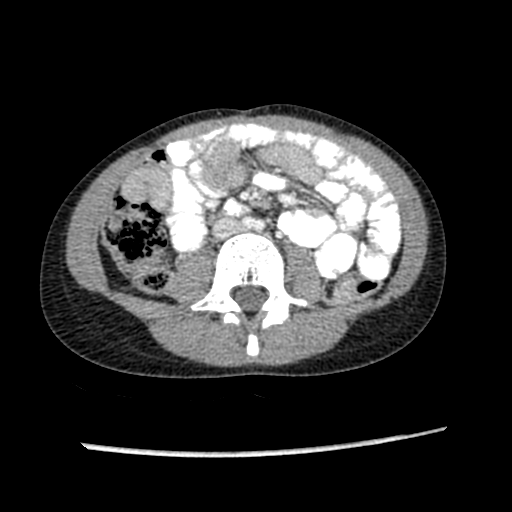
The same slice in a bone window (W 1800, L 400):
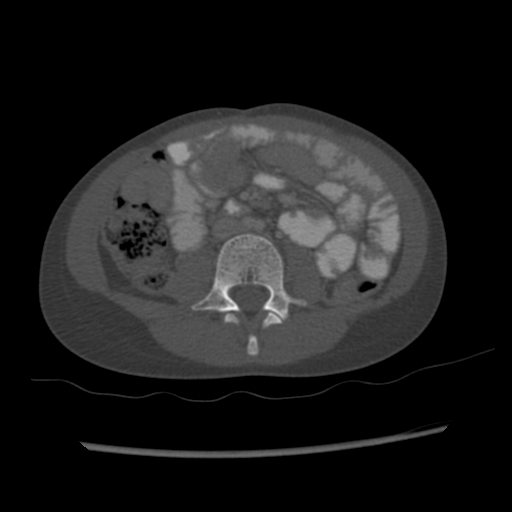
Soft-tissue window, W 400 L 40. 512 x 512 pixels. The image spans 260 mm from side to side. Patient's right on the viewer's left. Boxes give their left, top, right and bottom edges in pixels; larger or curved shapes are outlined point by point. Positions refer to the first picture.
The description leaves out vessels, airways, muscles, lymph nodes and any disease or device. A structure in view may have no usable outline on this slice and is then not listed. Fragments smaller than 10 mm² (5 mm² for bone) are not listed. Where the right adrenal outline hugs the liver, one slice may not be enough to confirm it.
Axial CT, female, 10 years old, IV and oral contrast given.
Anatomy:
Small intestine: outline (241, 122) (327, 138) (359, 156) (379, 174) (393, 194) (401, 221) (400, 244) (384, 278) (369, 277) (354, 260) (339, 276) (326, 279) (318, 271) (314, 253) (278, 229) (277, 218) (286, 210) (329, 204) (308, 185) (297, 184) (273, 191) (245, 183) (233, 189) (232, 194) (250, 211) (243, 216) (218, 217) (208, 227) (205, 244) (199, 249) (183, 252) (175, 249) (166, 214) (162, 210) (149, 200) (132, 200) (122, 194) (122, 182) (133, 170) (143, 166) (166, 169) (170, 165) (166, 148) (170, 142); about 62.6 cm² on this slice
Large intestine: outline (115, 195) (131, 202) (148, 202) (165, 217) (169, 233) (169, 261) (173, 274) (167, 288) (159, 295) (144, 291) (131, 283) (100, 242) (100, 227) (109, 201); left=148, top=148, right=169, bottom=167; left=329, top=271, right=382, bottom=305; about 17.2 cm² on this slice
Skeleton: outline (245, 234) (263, 237) (271, 243) (281, 257) (283, 288) (290, 297) (306, 302) (304, 305) (291, 303) (287, 317) (281, 323) (266, 327) (262, 324) (267, 314) (262, 307) (269, 297) (269, 291) (265, 286) (253, 283) (250, 276) (245, 283) (242, 280) (228, 292) (239, 307) (238, 311) (232, 313) (238, 320) (236, 323) (225, 322) (223, 312) (192, 308) (211, 290) (216, 263) (224, 244); left=247, top=335, right=258, bottom=355
Outer skin contour: outline (269, 104) (299, 105) (350, 122) (391, 146) (423, 179) (433, 196) (443, 226) (445, 276) (437, 307) (421, 332) (403, 348) (375, 363) (311, 376) (149, 377) (103, 367) (65, 346) (44, 316) (39, 277) (48, 230) (74, 186) (112, 151) (172, 118) (199, 110)